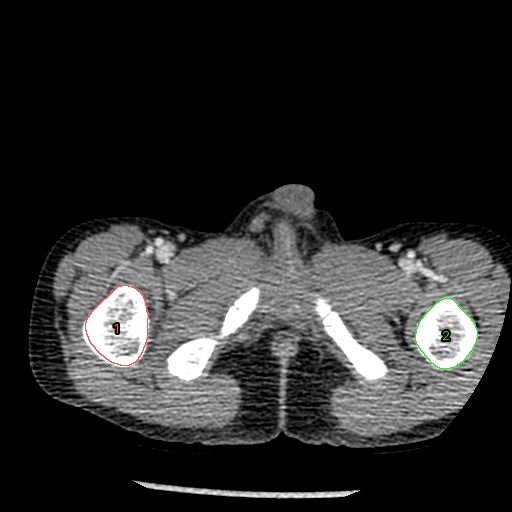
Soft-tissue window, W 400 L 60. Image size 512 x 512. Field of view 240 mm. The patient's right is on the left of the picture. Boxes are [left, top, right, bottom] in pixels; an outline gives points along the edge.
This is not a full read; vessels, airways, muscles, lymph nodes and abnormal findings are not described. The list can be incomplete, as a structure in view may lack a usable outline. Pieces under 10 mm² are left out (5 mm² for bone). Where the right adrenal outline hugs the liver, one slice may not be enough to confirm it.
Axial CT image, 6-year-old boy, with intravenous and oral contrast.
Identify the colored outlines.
1: right proximal femur
2: left proximal femur
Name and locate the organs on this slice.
| Structure | Location |
|---|---|
| Gonad (testis) | [249, 214, 267, 231] |
| Right proximal femur | outline 121,285 132,286 140,291 148,312 145,345 138,359 129,365 120,365 106,359 90,343 85,330 85,322 91,311 117,286 |
| Left proximal femur | outline 443,298 453,299 471,318 477,329 476,342 466,358 456,366 445,369 431,363 415,341 415,332 420,319 436,302 |
| Other bones | outline 203,337 215,340 217,343 214,345 213,350 201,371 201,374 190,380 181,379 178,376 171,374 168,369 167,359 183,344; outline 252,288 256,288 259,291 258,299 254,309 248,315 246,320 234,331 227,335 219,337 221,335 223,322 230,307 234,304 236,300; outline 318,299 324,300 330,306 330,310 338,315 348,332 362,347 372,352 382,361 387,370 382,377 369,380 356,370 343,350 326,331 323,318 316,310 316,302 |
| Outer skin contour | outline 285,185 306,188 337,225 351,236 365,236 410,222 456,222 481,226 510,240 510,303 493,350 471,393 439,432 416,443 381,448 309,445 289,439 229,447 167,443 131,433 66,405 40,386 32,371 28,352 30,310 42,265 62,235 90,220 119,216 151,218 212,230 226,224 257,197 |